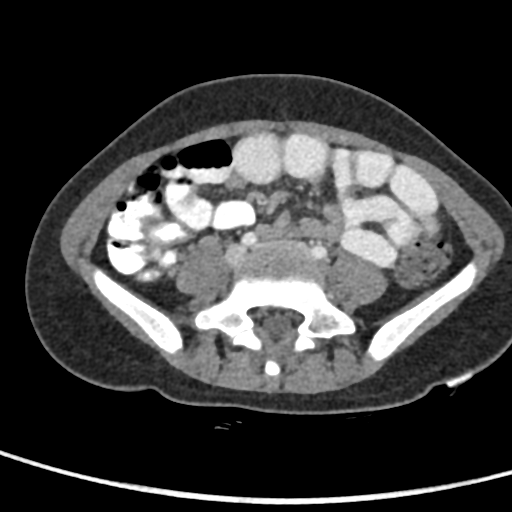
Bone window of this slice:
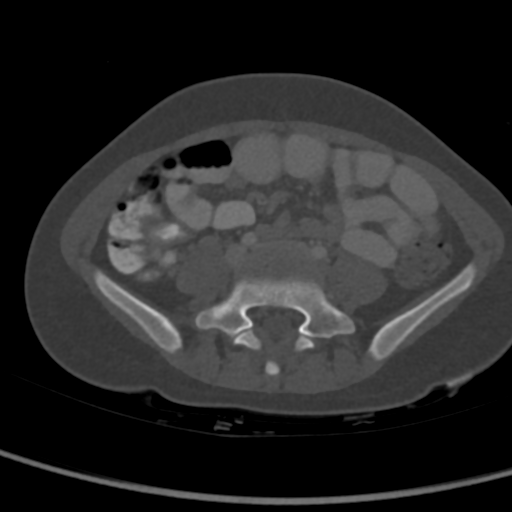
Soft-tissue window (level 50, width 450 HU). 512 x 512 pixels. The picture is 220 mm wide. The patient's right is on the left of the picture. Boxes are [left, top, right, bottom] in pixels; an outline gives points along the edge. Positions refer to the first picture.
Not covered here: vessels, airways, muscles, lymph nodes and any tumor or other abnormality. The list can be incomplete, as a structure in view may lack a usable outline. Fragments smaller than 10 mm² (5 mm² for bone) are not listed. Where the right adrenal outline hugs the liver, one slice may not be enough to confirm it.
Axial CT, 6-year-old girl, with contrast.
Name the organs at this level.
Small intestine and large intestine.
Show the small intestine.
Outline 254,131 271,132 281,137 298,132 319,138 332,148 375,151 391,156 397,164 404,164 421,175 434,191 438,201 439,230 432,235 421,231 406,242 389,267 378,266 336,242 322,238 264,240 257,235 255,229 259,224 272,224 284,209 289,210 292,221 314,218 328,224 330,220 322,209 338,200 329,168 317,183 284,174 264,185 249,182 243,189 229,189 219,182 200,184 197,188 199,194 211,204 230,200 249,202 255,222 228,229 205,226 193,238 174,245 164,246 152,241 147,232 148,224 171,217 164,197 168,178 163,174 160,159 188,144 213,138 225,138 232,143; [266, 190, 291, 214].
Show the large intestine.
Outline 153,163 158,164 161,169 164,215 160,219 149,221 145,225 145,234 151,243 160,248 174,248 176,257 173,265 162,275 143,282 120,272 111,264 106,245 107,225 113,206 130,181; [394, 233, 452, 289].
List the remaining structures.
- Bones: outline 96,271 100,271 133,296 164,315 179,333 181,346 172,353 160,347 133,318 111,302 101,292 94,279; outline 266,278 276,281 289,278 312,281 319,286 325,298 352,321 354,330 330,337 312,337 312,348 297,350 295,343 300,335 298,328 305,316 291,307 271,304 255,305 246,310 253,323 253,334 260,342 258,349 235,344 233,338 219,328 204,329 196,325 197,315 224,301 237,282; [265, 361, 279, 375]; outline 470,264 474,266 475,274 467,289 434,310 388,355 379,360 371,355 368,350 372,340 386,323 428,298
- Skin surface: outline 256,73 320,76 375,94 424,126 510,198 509,352 460,384 436,390 398,407 357,415 282,415 189,405 153,393 119,391 95,385 71,373 51,356 30,319 25,272 34,234 55,195 92,157 167,97 201,82